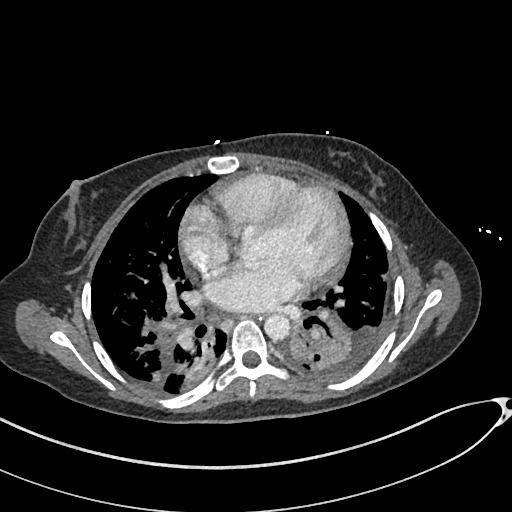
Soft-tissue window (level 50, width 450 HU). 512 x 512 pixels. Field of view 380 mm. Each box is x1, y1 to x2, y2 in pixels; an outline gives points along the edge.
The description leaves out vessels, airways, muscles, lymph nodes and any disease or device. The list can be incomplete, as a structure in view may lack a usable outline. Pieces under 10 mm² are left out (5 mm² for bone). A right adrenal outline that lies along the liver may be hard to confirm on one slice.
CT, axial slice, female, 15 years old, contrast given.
Anatomy:
| Structure | Location |
|---|---|
| Right breast | outline [74, 180, 83, 181, 80, 191, 80, 199, 89, 234, 85, 246, 78, 251, 73, 251, 66, 245, 68, 226, 64, 222, 58, 220, 69, 204, 69, 189] |
| Right lung | outline [204, 174, 213, 174, 216, 179, 189, 202, 177, 228, 177, 252, 183, 274, 173, 277, 163, 261, 159, 264, 165, 289, 164, 314, 159, 319, 144, 316, 140, 328, 143, 342, 135, 347, 140, 355, 153, 353, 157, 367, 149, 372, 147, 379, 139, 379, 113, 360, 100, 338, 92, 315, 92, 276, 110, 236, 143, 195, 174, 178]; x1=196 y1=326 x2=205 y2=335; x1=215 y1=330 x2=225 y2=353 |
| Heart | outline [247, 169, 305, 176, 325, 184, 339, 196, 349, 224, 350, 254, 339, 279, 321, 294, 274, 311, 250, 312, 220, 309, 204, 301, 194, 291, 179, 254, 181, 220, 190, 203, 202, 191, 228, 174] |
| Esophagus | x1=231 y1=314 x2=265 y2=324 |
| Spinal canal | x1=242 y1=351 x2=259 y2=367 |
| Left breast | outline [331, 147, 351, 149, 365, 157, 388, 182, 392, 193, 392, 202, 388, 205, 380, 205, 355, 185, 328, 159, 326, 152] |
| Left lung | x1=329 y1=296 x2=337 y2=303; outline [344, 196, 356, 202, 371, 222, 383, 245, 387, 261, 387, 269, 380, 274, 385, 283, 381, 318, 377, 324, 364, 323, 355, 329, 340, 316, 340, 309, 346, 305, 346, 299, 341, 296, 344, 287, 340, 281, 346, 273, 354, 246, 352, 226, 343, 201] |
| Bones | outline [56, 331, 61, 331, 70, 341, 83, 361, 98, 375, 107, 380, 114, 387, 114, 389, 110, 389, 101, 382, 80, 361, 71, 349, 67, 346, 62, 346, 52, 341, 50, 339, 50, 336]; x1=81 y1=283 x2=90 y2=318; outline [94, 342, 98, 343, 102, 347, 110, 359, 114, 369, 123, 379, 123, 381, 111, 374, 100, 361, 94, 349]; outline [210, 375, 211, 376, 209, 380, 213, 382, 210, 391, 194, 402, 179, 408, 170, 408, 161, 403, 161, 400, 168, 400, 192, 390]; x1=208 y1=156 x2=238 y2=173; outline [246, 320, 252, 321, 261, 332, 266, 347, 266, 361, 271, 366, 284, 371, 286, 376, 283, 378, 270, 373, 259, 376, 252, 381, 255, 384, 253, 395, 250, 395, 249, 393, 249, 384, 251, 380, 239, 375, 222, 389, 218, 390, 216, 388, 216, 382, 233, 366, 235, 361, 232, 350, 234, 329, 239, 323] with a hole [249, 349, 257, 352, 262, 360, 261, 363, 253, 369, 247, 368, 242, 364, 242, 354]; x1=219 y1=351 x2=230 y2=365; outline [393, 332, 395, 334, 394, 340, 389, 351, 380, 364, 367, 377, 345, 389, 332, 389, 328, 386, 332, 384, 340, 384, 359, 372, 379, 349, 387, 337]; outline [371, 213, 385, 226, 391, 240, 390, 249, 387, 247, 373, 224, 370, 216]; outline [438, 289, 441, 292, 441, 297, 439, 301, 436, 304, 427, 308, 423, 312, 410, 338, 397, 355, 391, 361, 389, 361, 390, 355, 394, 349, 411, 332, 428, 295, 434, 290]; x1=394 y1=276 x2=404 y2=313 |
| Skin surface | outline [278, 133, 326, 134, 368, 148, 404, 176, 462, 244, 477, 270, 481, 298, 471, 329, 450, 355, 415, 379, 347, 407, 303, 417, 223, 424, 158, 423, 116, 415, 73, 401, 1, 363, 0, 280, 24, 261, 40, 223, 73, 179, 89, 178, 158, 152] |